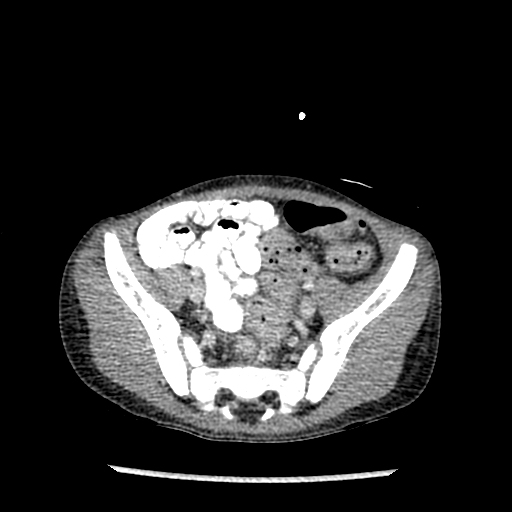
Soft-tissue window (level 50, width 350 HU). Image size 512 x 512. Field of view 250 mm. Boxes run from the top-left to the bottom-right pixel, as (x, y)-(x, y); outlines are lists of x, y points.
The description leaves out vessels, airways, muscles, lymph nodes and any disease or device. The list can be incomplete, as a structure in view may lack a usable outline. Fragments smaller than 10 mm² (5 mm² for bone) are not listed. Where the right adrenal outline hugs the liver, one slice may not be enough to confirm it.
Transverse CT slice, 6 y, boy, IV and oral contrast given.
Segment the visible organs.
Small intestine: outline (235, 197) (271, 201) (279, 212) (279, 220) (259, 237) (257, 285) (245, 305) (241, 329) (231, 334) (219, 328) (208, 315) (204, 277) (198, 267) (175, 263) (152, 270) (142, 261) (136, 245) (138, 226) (173, 204) (197, 198)
Large intestine: outline (289, 199) (334, 206) (360, 218) (374, 236) (375, 256) (369, 267) (354, 273) (338, 273) (316, 265) (302, 284) (284, 339) (274, 346) (243, 352) (238, 348) (238, 340) (244, 331) (248, 304) (258, 290) (263, 265) (260, 241) (266, 233) (282, 225) (283, 203)
Bones: outline (108, 232) (116, 235) (127, 264) (140, 285) (175, 318) (181, 335) (177, 336) (176, 343) (185, 364) (188, 389) (195, 367) (185, 355) (185, 337) (192, 339) (202, 364) (209, 369) (297, 370) (305, 351) (313, 344) (315, 357) (303, 372) (304, 393) (293, 408) (288, 412) (281, 410) (283, 403) (275, 389) (243, 398) (221, 386) (213, 395) (213, 407) (209, 410) (201, 407) (191, 391) (183, 395) (176, 393) (162, 373) (144, 325) (116, 291) (107, 272) (104, 237); (224, 408)-(231, 417); (262, 410)-(271, 419); outline (404, 243) (412, 245) (417, 250) (407, 283) (398, 296) (356, 335) (345, 355) (346, 361) (321, 398) (314, 402) (308, 399) (305, 396) (310, 377) (323, 354) (320, 340) (322, 332) (333, 321) (360, 306) (373, 293) (388, 273)
Skin surface: outline (234, 174) (279, 174) (315, 182) (412, 228) (430, 244) (441, 280) (439, 344) (427, 384) (408, 405) (380, 419) (312, 439) (285, 443) (215, 441) (137, 417) (95, 393) (76, 374) (60, 335) (58, 300) (64, 269) (80, 239) (101, 220) (140, 208) (193, 184)